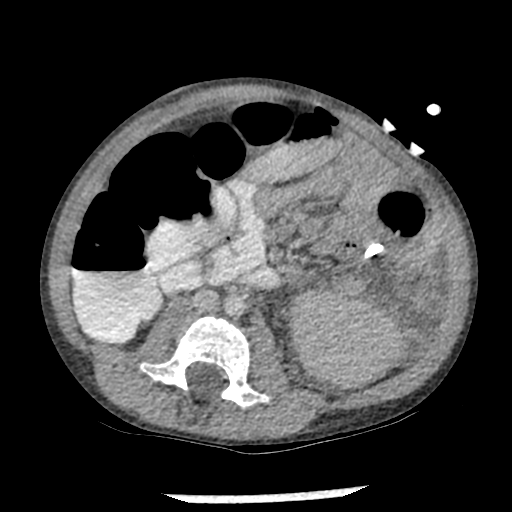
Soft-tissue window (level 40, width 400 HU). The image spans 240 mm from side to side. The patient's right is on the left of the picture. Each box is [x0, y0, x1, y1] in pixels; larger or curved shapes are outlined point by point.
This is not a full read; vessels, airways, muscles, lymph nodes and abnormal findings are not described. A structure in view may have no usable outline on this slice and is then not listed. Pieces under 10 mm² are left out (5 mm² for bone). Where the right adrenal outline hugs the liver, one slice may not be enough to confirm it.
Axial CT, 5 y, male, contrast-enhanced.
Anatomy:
| Label | Position |
|---|---|
| Liver | outline 322,139 339,140 342,145 341,149 328,161 310,171 274,182 260,182 241,176 243,168 249,162 267,152 283,146 |
| Duodenum | [256, 294, 265, 305] |
| Small intestine | outline 312,106 321,106 329,111 396,166 419,191 441,232 450,274 447,311 427,350 408,366 400,366 406,355 407,338 397,323 371,301 329,285 333,276 353,266 331,255 310,254 311,245 324,233 337,207 327,197 296,202 265,223 263,237 267,261 283,280 275,289 231,282 203,285 167,297 150,267 147,255 149,235 163,223 188,226 198,220 210,220 216,210 213,194 217,184 235,179 261,184 288,183 308,176 337,156 343,148 343,141 336,137 282,142 291,134 298,115 with a hole 212,225 239,228 242,232 231,242 220,245 210,231 |
| Large intestine | outline 258,100 280,102 294,111 293,124 287,135 267,147 252,148 236,175 213,186 214,211 209,218 199,217 187,223 162,221 147,234 145,258 163,297 160,309 149,321 143,321 135,336 128,341 106,344 90,339 79,328 74,314 70,255 82,213 105,183 112,166 135,143 150,134 189,132 206,122 223,120 242,103; [212, 227, 240, 243]; outline 317,288 361,299 395,323 405,338 406,347 403,357 391,371 356,387 322,383 304,371 292,345 289,306 298,295 |
| Bones | outline 209,316 225,320 244,336 249,358 245,382 253,391 265,395 268,398 266,401 243,407 223,398 221,394 230,382 224,368 215,361 209,364 202,360 191,362 184,370 187,389 154,379 141,369 141,364 146,362 168,362 191,325 200,318 |
| Skin surface | outline 231,77 267,78 297,84 379,120 387,136 396,139 412,154 425,157 443,175 459,199 471,227 477,255 478,281 473,315 461,350 445,377 425,399 408,411 371,427 315,441 249,447 209,446 159,436 119,419 81,386 58,353 42,310 40,266 50,222 69,183 98,145 150,102 188,84 |